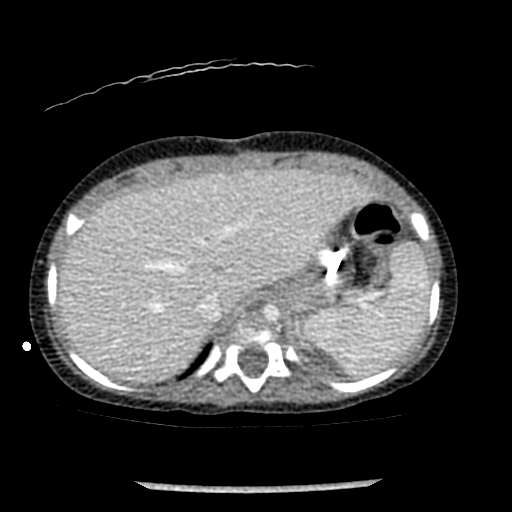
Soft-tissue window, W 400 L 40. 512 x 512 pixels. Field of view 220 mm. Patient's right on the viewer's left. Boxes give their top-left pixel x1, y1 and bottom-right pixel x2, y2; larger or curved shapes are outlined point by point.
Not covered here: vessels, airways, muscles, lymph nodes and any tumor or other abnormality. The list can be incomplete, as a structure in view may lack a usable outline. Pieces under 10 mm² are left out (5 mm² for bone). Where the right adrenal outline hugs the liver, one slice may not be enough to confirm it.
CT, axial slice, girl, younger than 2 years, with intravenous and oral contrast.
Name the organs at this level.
Liver, spinal canal, stomach, left adrenal gland, spleen, large intestine and small intestine.
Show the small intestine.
Outline [381, 233, 388, 233, 400, 239, 389, 249, 389, 253, 382, 252, 378, 256, 375, 256, 365, 249, 361, 245, 361, 243].
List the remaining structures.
Liver: outline [268, 167, 346, 172, 376, 185, 386, 198, 365, 201, 349, 209, 329, 229, 302, 269, 266, 283, 234, 312, 226, 312, 217, 294, 199, 297, 194, 309, 209, 330, 196, 353, 177, 373, 151, 381, 125, 381, 98, 371, 76, 353, 60, 321, 58, 286, 66, 248, 88, 216, 108, 199, 131, 190, 196, 174]
Spinal canal: x1=237 y1=344 x2=270 y2=377
Stomach: outline [333, 228, 346, 238, 353, 254, 355, 271, 350, 283, 336, 299, 328, 303, 300, 310, 291, 309, 280, 298, 277, 288, 279, 281, 300, 273]
Left adrenal gland: outline [294, 317, 297, 317, 298, 319, 303, 339, 313, 348, 316, 355, 306, 351, 298, 344, 294, 333]
Spleen: outline [412, 240, 425, 256, 430, 279, 425, 327, 402, 361, 365, 378, 354, 379, 336, 359, 304, 336, 304, 323, 311, 314, 325, 308, 365, 306, 381, 300, 391, 283, 392, 249, 397, 244]
Large intestine: x1=349 y1=202 x2=404 y2=241; x1=371 y1=254 x2=389 y2=286
Bones: x1=48 y1=266 x2=56 y2=303; x1=67 y1=214 x2=82 y2=234; outline [73, 353, 93, 369, 106, 377, 110, 382, 118, 386, 122, 386, 126, 389, 110, 387, 90, 377, 73, 360, 71, 356, 71, 354]; x1=198 y1=346 x2=220 y2=375; outline [271, 342, 277, 344, 280, 347, 282, 361, 289, 373, 287, 375, 268, 375, 256, 391, 252, 391, 241, 377, 235, 372, 229, 374, 220, 381, 215, 376, 216, 371, 225, 365, 227, 349, 230, 346, 235, 345, 239, 346, 237, 350, 236, 362, 242, 374, 250, 379, 259, 378, 265, 371, 269, 362, 268, 352, 264, 348, 264, 346]; x1=251 y1=331 x2=270 y2=343; x1=286 y1=347 x2=297 y2=360; outline [392, 369, 393, 371, 384, 379, 373, 385, 357, 391, 341, 391, 332, 385, 333, 383, 357, 382]; x1=411 y1=213 x2=428 y2=239; x1=429 y1=283 x2=438 y2=322
Skin surface: outline [280, 130, 328, 134, 366, 148, 404, 175, 437, 213, 455, 261, 457, 304, 449, 338, 432, 367, 416, 381, 383, 397, 338, 411, 299, 415, 192, 415, 142, 411, 94, 401, 67, 386, 34, 344, 28, 303, 36, 249, 50, 218, 66, 195, 107, 158, 142, 142, 170, 136, 239, 137]